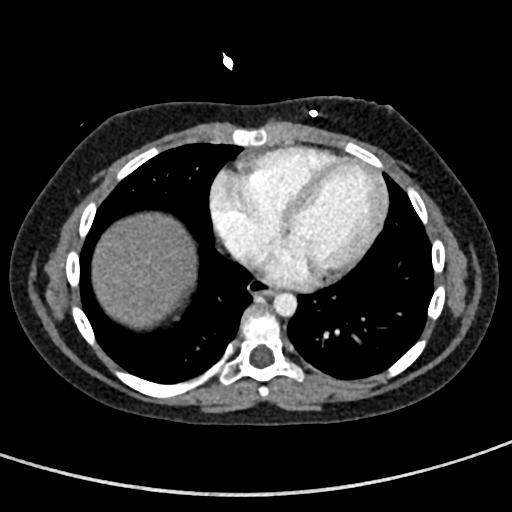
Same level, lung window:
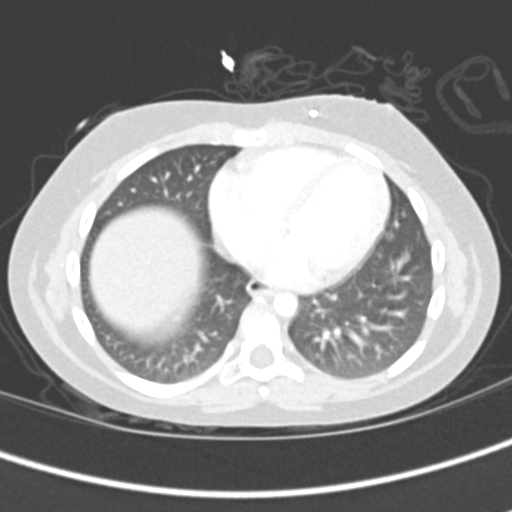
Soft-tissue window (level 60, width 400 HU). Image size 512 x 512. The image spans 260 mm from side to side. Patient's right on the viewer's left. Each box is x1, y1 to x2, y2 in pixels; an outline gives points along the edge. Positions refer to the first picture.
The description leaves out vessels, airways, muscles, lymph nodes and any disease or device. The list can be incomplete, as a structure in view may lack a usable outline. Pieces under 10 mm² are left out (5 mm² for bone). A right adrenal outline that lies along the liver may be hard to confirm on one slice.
Axial CT image, 5-year-old girl, with contrast.
Outlined structures:
- Right lung: outline [187, 144, 229, 144, 240, 148, 214, 176, 209, 187, 208, 209, 213, 247, 249, 273, 251, 278, 245, 288, 251, 300, 239, 318, 235, 335, 214, 363, 181, 381, 160, 383, 123, 368, 96, 339, 82, 305, 80, 255, 96, 212, 117, 185, 150, 159] with a hole [144, 208, 161, 208, 177, 215, 200, 244, 198, 291, 182, 321, 171, 332, 159, 337, 134, 335, 110, 321, 95, 301, 89, 282, 91, 253, 99, 235, 115, 219]
- Liver: outline [142, 212, 161, 213, 176, 220, 195, 249, 195, 273, 189, 294, 172, 317, 151, 328, 127, 326, 112, 318, 101, 305, 93, 284, 94, 254, 103, 234, 118, 221]
- Heart: outline [288, 146, 316, 147, 366, 162, 380, 174, 388, 196, 381, 229, 364, 254, 340, 278, 311, 292, 276, 285, 250, 270, 220, 239, 210, 208, 214, 179, 231, 160, 253, 150]
- Esophagus: x1=247 y1=279 x2=270 y2=293
- Spinal canal: x1=250 y1=346 x2=272 y2=369
- Left lung: outline [389, 179, 406, 194, 431, 247, 433, 290, 425, 323, 415, 342, 385, 369, 354, 379, 335, 377, 314, 366, 297, 351, 288, 336, 288, 324, 298, 308, 299, 296, 335, 284, 368, 252, 384, 228, 388, 215]
- Left nipple region: x1=385 y1=105 x2=393 y2=116
- Bones: x1=66 y1=252 x2=79 y2=285; outline [74, 308, 78, 308, 85, 315, 93, 333, 92, 343, 90, 343, 79, 330, 73, 316]; x1=79 y1=203 x2=95 y2=236; outline [267, 314, 273, 317, 277, 324, 284, 359, 300, 370, 301, 380, 282, 374, 277, 374, 267, 380, 242, 375, 225, 384, 221, 381, 220, 374, 215, 372, 201, 383, 179, 394, 156, 397, 131, 387, 117, 374, 119, 372, 129, 374, 161, 385, 192, 383, 221, 360, 230, 344, 232, 349, 225, 362, 232, 362, 240, 354, 241, 346, 247, 339, 244, 325, 250, 317, 257, 318] with a hole [261, 343, 271, 349, 274, 362, 259, 369, 249, 363, 249, 353]; outline [152, 148, 154, 148, 157, 151, 157, 153, 145, 160, 123, 177, 118, 178, 118, 173, 127, 163]; x1=233 y1=130 x2=266 y2=145; x1=346 y1=143 x2=381 y2=167; outline [421, 341, 424, 342, 424, 346, 418, 356, 403, 370, 394, 375, 391, 375, 389, 370, 390, 368, 413, 346]; x1=408 y1=189 x2=427 y2=222; x1=428 y1=287 x2=444 y2=318; x1=432 y1=241 x2=444 y2=271
- Skin surface: outline [309, 96, 347, 96, 387, 106, 391, 104, 431, 144, 477, 206, 495, 249, 498, 290, 485, 334, 461, 370, 431, 395, 402, 409, 356, 421, 304, 425, 194, 425, 143, 417, 101, 403, 60, 376, 35, 349, 20, 324, 10, 293, 9, 267, 14, 241, 26, 214, 74, 148, 106, 119, 141, 106, 196, 101, 257, 104]